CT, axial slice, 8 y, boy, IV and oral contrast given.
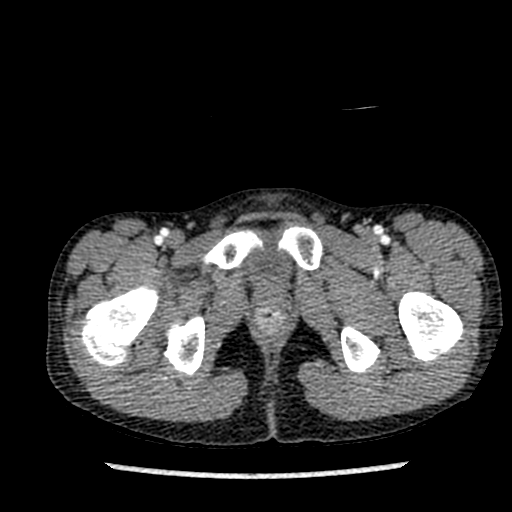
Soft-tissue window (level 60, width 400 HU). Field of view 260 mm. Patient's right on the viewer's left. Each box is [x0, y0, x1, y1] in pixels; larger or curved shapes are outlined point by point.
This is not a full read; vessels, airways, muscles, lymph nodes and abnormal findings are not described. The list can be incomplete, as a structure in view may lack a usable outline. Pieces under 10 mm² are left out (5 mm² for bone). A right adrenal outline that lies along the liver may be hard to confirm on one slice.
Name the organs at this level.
Right proximal femur, urinary bladder, rectum, prostate and left proximal femur.
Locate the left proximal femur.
Outline 410,292 427,296 445,304 459,319 461,325 459,337 439,357 431,359 420,357 414,351 404,331 399,318 399,309 403,297.
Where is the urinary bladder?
Outline 261,247 279,248 290,257 293,272 292,276 286,283 265,282 252,285 247,281 243,271 245,259 251,251.
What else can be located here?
Right proximal femur: outline 135,288 157,293 153,311 128,345 129,352 124,362 114,366 103,365 87,353 82,343 80,329 84,317 91,308
Rectum: outline 263,303 277,305 282,310 282,327 281,330 274,335 264,333 255,322 256,312 259,306
Prostate: [257, 285, 283, 300]
Other bones: outline 198,317 201,318 204,323 204,350 199,367 190,375 175,369 174,365 170,362 164,352 168,345 168,331 173,325 176,324 181,327 190,320; outline 240,231 252,232 261,241 261,243 256,243 252,245 241,261 236,266 228,269 221,268 216,263 206,260 205,257 207,254 221,240 231,233; outline 295,226 310,229 315,233 320,241 321,251 319,264 315,269 303,268 286,248 281,247 278,244 282,238 283,233 287,229; outline 347,327 351,327 366,336 379,350 375,361 362,372 351,370 345,362 341,345 341,333
Skin surface: outline 274,187 298,188 356,206 437,205 458,213 477,230 497,270 501,323 489,359 477,383 463,400 419,427 381,439 336,445 263,443 219,449 177,445 124,429 78,408 59,393 46,364 48,291 56,261 79,228 107,214 186,210 234,192